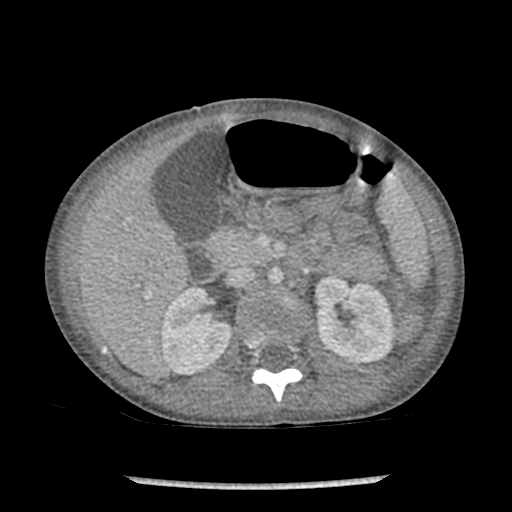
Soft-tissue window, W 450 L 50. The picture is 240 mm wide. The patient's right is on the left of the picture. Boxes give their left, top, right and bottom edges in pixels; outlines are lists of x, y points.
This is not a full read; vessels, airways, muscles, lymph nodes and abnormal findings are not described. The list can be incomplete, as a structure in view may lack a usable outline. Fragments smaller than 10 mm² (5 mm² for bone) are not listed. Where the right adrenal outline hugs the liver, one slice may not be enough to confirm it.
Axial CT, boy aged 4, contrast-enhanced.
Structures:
Liver: outline (189, 132) (185, 139) (154, 163) (149, 174) (149, 189) (157, 217) (181, 249) (185, 261) (184, 285) (167, 302) (159, 328) (159, 353) (167, 374) (150, 376) (132, 369) (92, 318) (82, 292) (80, 243) (90, 209) (108, 178) (160, 142). Gallbladder at outline (201, 131) (220, 132) (224, 138) (224, 158) (218, 182) (222, 217) (218, 228) (209, 237) (185, 243) (172, 232) (160, 211) (154, 194) (154, 171) (168, 155). Right kidney: outline (187, 288) (198, 288) (207, 292) (214, 301) (215, 320) (226, 322) (230, 327) (230, 336) (221, 355) (212, 364) (196, 373) (174, 371) (166, 363) (163, 355) (166, 312) (171, 302). The duodenum is at left=182, top=244, right=216, bottom=283. The pancreas is at left=206, top=228, right=259, bottom=272. Stomach: outline (250, 117) (295, 120) (349, 138) (360, 156) (354, 177) (341, 189) (324, 194) (274, 195) (241, 186) (232, 178) (226, 165) (225, 129) (232, 121). Spinal canal: left=260, top=341, right=290, bottom=371. Left kidney at outline (325, 277) (370, 284) (382, 293) (394, 322) (393, 343) (385, 355) (369, 362) (356, 362) (334, 353) (324, 344) (319, 332) (319, 309) (315, 291) (319, 280). Spleen: outline (389, 173) (397, 175) (402, 181) (419, 212) (425, 229) (428, 266) (415, 287) (410, 287) (406, 281) (392, 245) (389, 229) (379, 212) (380, 192) (384, 179). Bones: outline (288, 368) (294, 368) (298, 370) (302, 376) (297, 381) (288, 382) (284, 386) (279, 401) (276, 399) (274, 393) (267, 384) (255, 383) (252, 379) (254, 372) (258, 369) (264, 369) (272, 373) (278, 373). The skin surface is at outline (238, 98) (298, 100) (351, 116) (406, 152) (428, 174) (445, 198) (457, 225) (463, 252) (465, 284) (461, 318) (453, 343) (436, 372) (419, 391) (397, 407) (362, 421) (339, 425) (261, 429) (181, 425) (136, 407) (109, 388) (82, 362) (60, 330) (46, 292) (44, 257) (54, 215) (77, 177) (107, 147) (150, 120) (186, 108).